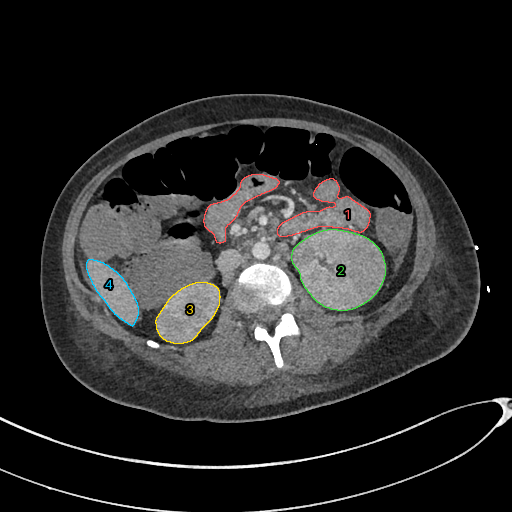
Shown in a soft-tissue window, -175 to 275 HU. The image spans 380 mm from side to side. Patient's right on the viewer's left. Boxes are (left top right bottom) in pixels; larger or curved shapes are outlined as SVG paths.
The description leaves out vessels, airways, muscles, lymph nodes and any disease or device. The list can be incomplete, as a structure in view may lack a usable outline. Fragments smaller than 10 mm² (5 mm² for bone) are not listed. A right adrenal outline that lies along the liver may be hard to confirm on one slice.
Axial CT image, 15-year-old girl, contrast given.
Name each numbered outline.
1: small bowel
2: left kidney
3: right kidney
4: liver
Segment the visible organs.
- Liver: outline M88 259L97 260L108 265L126 282L138 306V315L132 326L114 314L96 291L86 269V262Z; area 10.1 cm²
- Small bowel: outline M251 174H263L276 178L279 183L275 188L246 201L240 207L235 218L225 228V241L220 243L216 242L214 235L204 226L203 219L207 207L210 204L228 199L239 188L241 180Z; outline M329 178L336 180L339 186L337 195L339 198L348 196L369 211L370 217L367 227L363 231L358 232L341 227L318 226L292 235L279 236L277 228L282 222L302 212L319 211L335 205L333 202L321 201L313 196V192L318 184Z; area 24.5 cm²
- Large bowel: outline M244 123L295 126L332 134L337 145L331 174L318 179L287 182L253 166L243 167L238 173V184L233 193L224 199L200 205V244L211 254L215 277L192 280L172 292L158 308L143 310L120 271L122 259L114 255L104 261L87 256L80 247L78 230L86 210L98 199L106 180L116 176L129 158L179 136L219 132L228 126Z; outline M351 145L361 146L383 161L397 174L409 192L413 214L407 235L393 256L376 235L373 211L353 197L338 179V160L342 152Z; area 148.5 cm²
- Right kidney: outline M195 282H207L216 286L220 296L219 305L212 318L192 340L183 343L166 341L156 329V317L173 294Z; area 15.4 cm²
- Left kidney: outline M327 229L362 235L382 253L385 263L383 281L369 300L355 308L337 310L317 302L304 287L292 263V250L299 242Z; area 32.2 cm²
- Bone: (148 341 157 347); (239 264 290 304); outline M284 314H290L293 317L297 326V332L291 335H285L280 338L279 351L282 359V365L279 367L274 360V356L269 345L264 340L257 339L254 336V331L257 327H260L263 328L270 336H273L276 327L281 321L282 316Z
- Body surface (skin): outline M229 94L293 96L347 110L391 131L431 165L465 220L479 268L480 291L475 315L468 331L454 348L430 363L354 397L284 417L238 423L172 419L122 405L95 393L66 368L50 339L40 291L44 236L58 197L93 154L130 128L180 104Z